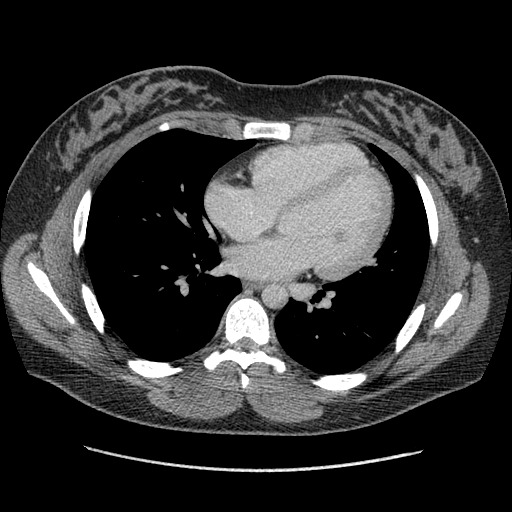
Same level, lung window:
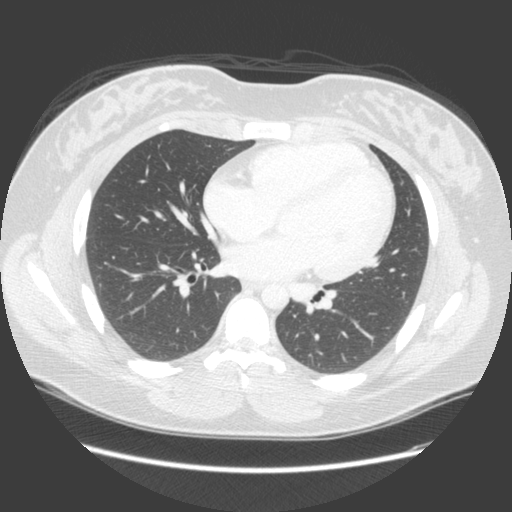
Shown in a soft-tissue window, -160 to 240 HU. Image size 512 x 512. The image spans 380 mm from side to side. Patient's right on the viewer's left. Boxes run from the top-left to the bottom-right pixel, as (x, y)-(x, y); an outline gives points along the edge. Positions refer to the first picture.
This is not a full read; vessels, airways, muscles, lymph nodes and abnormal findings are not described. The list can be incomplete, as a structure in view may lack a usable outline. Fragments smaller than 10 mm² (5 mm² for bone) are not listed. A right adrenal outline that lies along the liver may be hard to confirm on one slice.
Axial CT image, 14 y, female, with intravenous and oral contrast.
Anatomy:
Spinal canal: (235, 338)-(255, 350). Right lung at outline (177, 129) (227, 140) (251, 140) (253, 144) (220, 165) (203, 190) (201, 223) (220, 259) (210, 269) (203, 270) (198, 263) (193, 265) (196, 277) (202, 274) (214, 278) (232, 276) (239, 281) (241, 290) (229, 300) (213, 334) (204, 344) (176, 359) (158, 361) (137, 353) (104, 315) (86, 260) (86, 230) (92, 199) (116, 163) (146, 139) with a hole (182, 181) (184, 183) (183, 193) (179, 190) (179, 184) with a hole (172, 206) (188, 214) (195, 234) (176, 218) with a hole (161, 263) (170, 269) (161, 270) (159, 268) with a hole (189, 271) (190, 292) (184, 298) (173, 281) (179, 273) with a hole (131, 273) (139, 273) (140, 276) (135, 280). Left lung: outline (372, 146) (392, 158) (409, 175) (419, 192) (429, 236) (427, 261) (415, 300) (403, 324) (384, 347) (354, 369) (320, 373) (297, 361) (282, 346) (276, 334) (276, 317) (291, 300) (303, 304) (309, 314) (315, 309) (328, 310) (332, 307) (336, 291) (327, 285) (378, 264) (377, 252) (390, 232) (396, 198) (394, 185). Heart at outline (330, 138) (358, 141) (377, 161) (391, 187) (393, 205) (389, 224) (373, 255) (352, 273) (313, 283) (266, 284) (229, 273) (222, 264) (220, 234) (204, 205) (204, 192) (214, 173) (232, 158) (262, 144). The esophagus is at (242, 281)-(262, 289). The right breast is at outline (174, 67) (193, 67) (223, 74) (233, 83) (233, 95) (217, 108) (184, 109) (146, 117) (112, 137) (59, 188) (52, 189) (43, 181) (38, 170) (40, 143) (45, 132) (59, 118) (86, 97) (119, 80). Left breast: outline (325, 77) (355, 77) (391, 84) (432, 101) (452, 115) (474, 137) (495, 169) (502, 192) (496, 210) (485, 219) (465, 219) (428, 169) (395, 141) (345, 117) (298, 111) (294, 104) (296, 90). The skeleton is at outline (29, 263) (32, 263) (36, 268) (46, 275) (59, 302) (73, 318) (73, 323) (71, 323) (67, 319) (53, 301) (37, 286) (28, 269); (73, 192)-(89, 251); outline (83, 286) (88, 288) (91, 292) (101, 312) (103, 317) (102, 331) (100, 331) (96, 327) (88, 313) (82, 294); (129, 360)-(180, 377); (160, 123)-(168, 129); outline (228, 349) (239, 353) (244, 352) (247, 354) (262, 351) (270, 358) (282, 362) (284, 365) (284, 369) (279, 372) (272, 363) (266, 363) (263, 361) (255, 361) (245, 368) (243, 368) (237, 362) (230, 359) (220, 361) (212, 369) (208, 368) (204, 364) (205, 360) (213, 353) (216, 352) (219, 355); (226, 298)-(269, 344); (241, 374)-(248, 387); (244, 122)-(289, 139); (316, 374)-(364, 390); outline (422, 305) (424, 307) (423, 315) (416, 330) (405, 345) (401, 349) (397, 350) (397, 338) (400, 331) (413, 312); outline (418, 176) (429, 190) (436, 209) (438, 231) (435, 242) (432, 241) (430, 235) (426, 208) (416, 178); outline (456, 293) (461, 295) (459, 304) (453, 313) (441, 325) (436, 327) (434, 324) (437, 318) (450, 298). Outer skin contour at outline (163, 66) (204, 66) (249, 84) (299, 84) (333, 74) (374, 78) (417, 92) (458, 118) (488, 154) (510, 218) (510, 293) (495, 344) (480, 376) (470, 385) (398, 417) (359, 429) (300, 437) (193, 433) (141, 425) (98, 411) (34, 376) (20, 354) (1, 294) (1, 219) (12, 181) (40, 135) (76, 101) (113, 80).